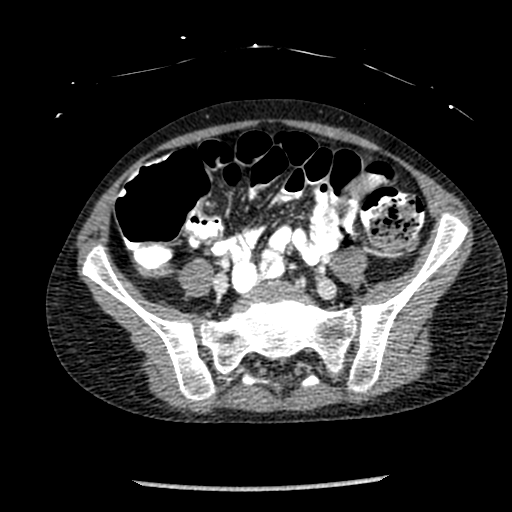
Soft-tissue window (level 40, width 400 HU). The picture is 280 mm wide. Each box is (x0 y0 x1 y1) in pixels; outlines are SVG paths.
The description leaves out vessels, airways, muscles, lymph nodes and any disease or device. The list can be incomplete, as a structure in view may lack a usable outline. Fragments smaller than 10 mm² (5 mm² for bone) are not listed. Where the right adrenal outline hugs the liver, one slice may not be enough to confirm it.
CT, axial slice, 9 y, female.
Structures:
Small bowel: outline M251 128L268 133L278 129L305 131L333 149L348 147L355 150L365 164L373 158L388 161L395 168L397 180L376 185L360 197L352 229L337 249L321 255L314 265H309L288 242L283 251V274L261 279L249 290L239 292L232 285L230 257L226 253L216 256L212 252V238L202 240L186 230L191 214L201 206L205 214L219 216L224 224V239L234 236L244 227L266 224L251 252L250 262L257 267L261 250L281 225H288L292 230L301 226L309 235L310 214L315 206L312 183L306 185L299 197L269 206L292 171V165L251 200L248 196L249 169L246 166L241 168L239 185L230 188L224 183L221 171L210 169L196 148L207 137L232 145L240 133Z
Large bowel: outline M180 147L193 148L200 155L211 177L212 189L188 215L181 232L170 245L173 255L168 267L171 272L161 277H147L130 261L114 218L113 201L123 182L136 168Z; (189 235 199 247); outline M381 185H392L404 192L417 194L424 205V218L419 232L409 244L396 251H384L370 244L359 213V205L363 197Z
Bone: outline M97 246L103 248L116 279L138 305L163 320L183 321L192 326L198 357L207 369L213 384L214 390L206 399L191 400L184 394L180 389L167 347L159 334L128 305L83 273L88 255Z; outline M282 300H293L327 312L351 308L355 321L354 338L345 350L341 367L337 371L329 370L322 356L314 348L306 346L289 355L276 357L248 351L235 367L221 372L214 363L211 349L202 342L201 324L227 321L254 303L272 304Z; (243 375 254 384); (303 375 318 385); outline M444 214L457 218L467 228L464 238L444 262L420 284L395 315L377 378L366 389L353 391L349 382L352 365L360 347L362 306L384 303L411 282L430 253Z
Body surface (skin): outline M262 98L318 102L345 110L382 128L436 166L484 219L503 256L510 277V296L487 360L463 388L422 407L373 418L278 424L179 423L115 407L81 387L62 366L52 346L46 321L48 281L76 218L95 188L130 149L166 124L214 104Z